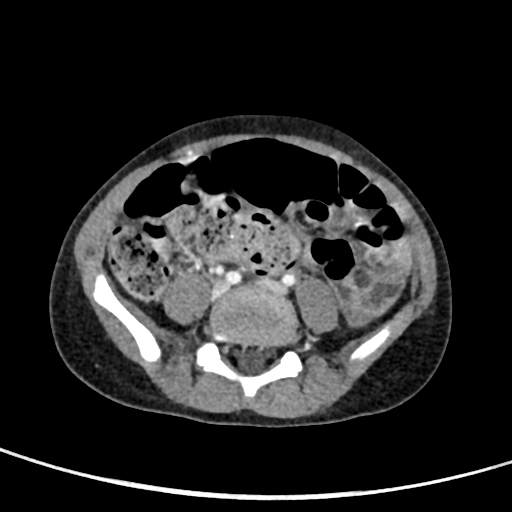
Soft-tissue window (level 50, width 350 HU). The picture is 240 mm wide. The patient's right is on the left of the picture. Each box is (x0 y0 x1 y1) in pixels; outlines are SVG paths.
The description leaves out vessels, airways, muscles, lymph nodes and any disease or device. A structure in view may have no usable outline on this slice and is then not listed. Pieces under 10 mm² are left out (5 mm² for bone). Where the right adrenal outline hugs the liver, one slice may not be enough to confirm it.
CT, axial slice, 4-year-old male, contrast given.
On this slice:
- Small bowel: outline M342 162L361 170L382 189L403 220L411 252L405 283L393 305L361 326H353L346 320L336 292L321 273L309 268L304 256L307 239L313 235H324L325 229L305 218L303 206L309 201L330 206L336 200Z
- Large bowel: outline M256 136L284 140L329 155L337 162V194L330 204L308 199L282 216L297 240L298 253L294 263L275 275H256L227 261L202 257L187 243L177 242L165 223L156 219L165 228L170 244L167 281L153 299H140L130 294L112 273L108 245L117 226L139 219L126 215L122 210L132 189L164 163L177 160L192 163L196 156H209L219 146Z
- Bone: outline M100 275L105 278L116 299L152 335L159 349V355L155 360L149 361L142 356L134 336L125 324L94 298L93 294L95 290L96 279Z; outline M209 343H212L217 348L220 360L239 377H256L268 372L280 363L281 359L287 352H293L298 357L301 369L294 376L281 377L262 384L252 396H247L244 392L242 383L237 378H229L212 371H206L204 367L197 362L199 349Z; (352 329 388 358)
- Body surface (skin): outline M238 114L297 116L344 132L406 184L435 225L450 273L452 308L449 337L443 356L429 380L396 407L366 417L323 425H212L112 401L83 383L60 356L50 326L49 290L60 247L81 208L114 173L165 136L199 121Z